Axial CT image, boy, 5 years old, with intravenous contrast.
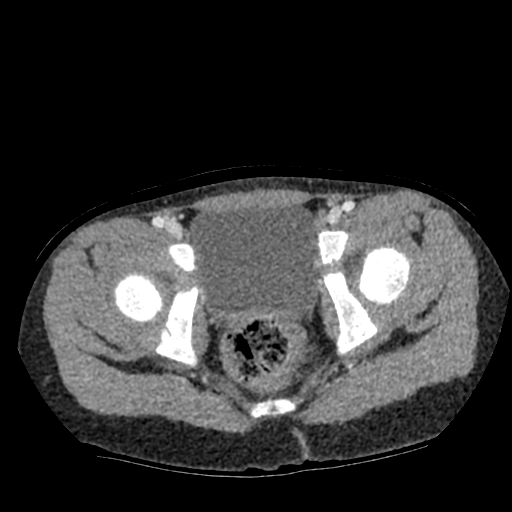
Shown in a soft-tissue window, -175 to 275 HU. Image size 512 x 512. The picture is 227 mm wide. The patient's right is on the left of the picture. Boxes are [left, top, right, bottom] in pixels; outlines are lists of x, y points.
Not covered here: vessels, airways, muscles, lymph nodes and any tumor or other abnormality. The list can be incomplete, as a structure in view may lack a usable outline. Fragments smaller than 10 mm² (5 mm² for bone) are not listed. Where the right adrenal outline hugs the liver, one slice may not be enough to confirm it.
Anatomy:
Urinary bladder: outline 294,202 306,207 320,226 317,234 318,288 311,313 303,319 265,311 228,318 215,317 206,304 190,240 192,218 203,211 229,212
Rectum: outline 257,314 273,315 294,322 306,334 306,352 299,371 283,390 273,394 255,393 237,384 226,373 220,357 219,342 226,328
Right femoral head: outline 131,273 140,273 149,278 159,294 161,307 157,314 149,320 133,320 126,316 116,304 114,298 116,286 124,276
Left femoral head: outline 382,246 401,251 405,255 410,269 409,280 405,289 396,299 387,303 378,303 370,300 360,290 358,284 359,275 366,256 371,250
Other bones: outline 194,287 198,290 198,293 192,316 190,341 195,362 189,364 162,355 156,351 156,348 162,340 162,331 167,329 166,322 175,296 179,292 186,292; outline 175,244 187,244 192,249 194,256 193,269 187,271 174,261 169,252 169,248 170,246; [252, 401, 271, 416]; [274, 400, 294, 412]; outline 323,231 342,231 347,234 344,249 340,257 337,260 333,259 331,263 322,262 320,247 318,244 319,235; outline 337,272 343,275 348,291 360,303 367,312 370,321 377,328 373,335 344,353 339,351 338,346 338,337 340,334 338,315 334,302 324,283 324,277 326,275
Skin surface: outline 269,175 329,177 402,185 443,200 470,222 507,279 510,301 485,367 464,402 437,433 417,444 355,459 268,470 210,471 163,465 106,451 81,439 60,419 41,393 24,362 19,345 24,305 48,254 71,230 106,210 201,184